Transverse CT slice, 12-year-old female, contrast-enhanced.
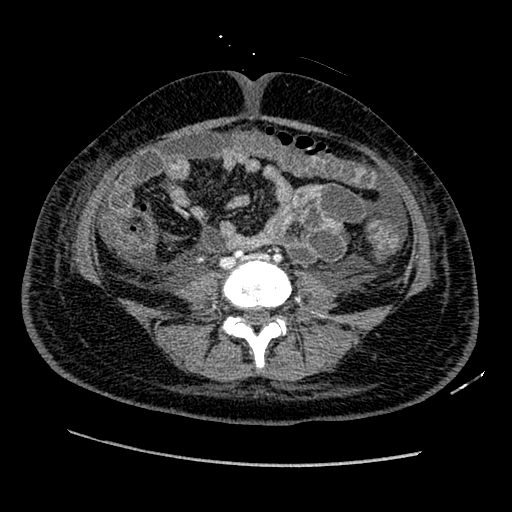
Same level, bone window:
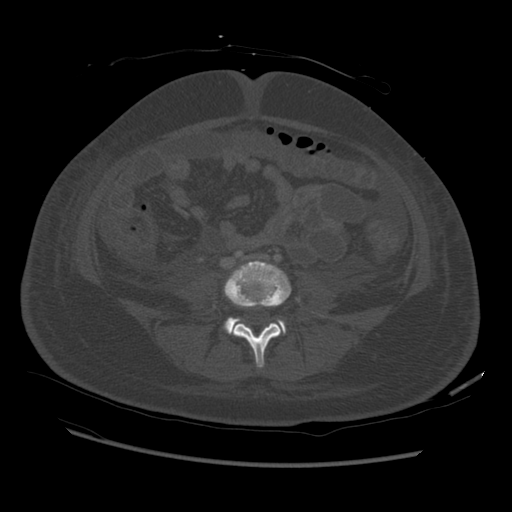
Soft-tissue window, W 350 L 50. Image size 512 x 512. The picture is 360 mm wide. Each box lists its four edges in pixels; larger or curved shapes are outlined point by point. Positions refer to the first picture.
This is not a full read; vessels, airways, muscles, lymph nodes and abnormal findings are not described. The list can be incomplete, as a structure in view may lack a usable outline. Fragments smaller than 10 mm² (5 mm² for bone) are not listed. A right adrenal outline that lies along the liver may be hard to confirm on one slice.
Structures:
The small intestine is at outline (178, 158) (184, 158) (189, 162) (189, 170) (182, 183) (182, 187) (188, 197) (199, 204) (203, 209) (206, 216) (206, 220) (203, 223) (198, 222) (190, 212) (177, 204) (162, 189) (162, 182) (166, 177) (168, 169) (171, 164); outline (267, 165) (275, 167) (291, 188) (338, 184) (365, 202) (367, 214) (362, 220) (342, 224) (347, 249) (339, 259) (299, 264) (277, 244) (219, 252) (212, 252) (202, 245) (203, 229) (223, 220) (228, 220) (238, 234) (252, 235) (262, 229) (279, 205) (275, 187) (263, 175); 44.5 cm². Large intestine at outline (139, 203) (144, 205) (147, 214) (154, 223) (153, 244) (157, 258) (147, 266) (133, 267) (119, 260) (106, 246) (97, 231) (96, 217) (103, 206) (120, 210); outline (258, 123) (321, 138) (337, 157) (355, 160) (371, 167) (376, 177) (374, 186) (360, 188) (336, 179) (294, 177) (282, 170) (275, 161) (245, 156) (228, 143) (236, 129); left=364, top=218, right=404, bottom=263; 45.3 cm². The bones are at left=223, top=261, right=291, bottom=307; outline (229, 317) (239, 318) (239, 320) (246, 326) (248, 326) (256, 336) (271, 322) (276, 323) (279, 319) (283, 321) (286, 330) (284, 333) (281, 332) (279, 335) (272, 337) (269, 340) (264, 350) (264, 363) (261, 367) (257, 366) (253, 350) (248, 341) (244, 337) (228, 333) (224, 328) (224, 323). Skin surface at outline (212, 70) (229, 70) (251, 77) (289, 72) (332, 85) (364, 104) (387, 123) (441, 181) (467, 234) (479, 304) (475, 345) (465, 365) (448, 386) (420, 403) (385, 415) (279, 426) (235, 425) (150, 411) (109, 399) (67, 381) (42, 358) (24, 324) (21, 286) (34, 227) (51, 187) (79, 152) (137, 102) (174, 80).